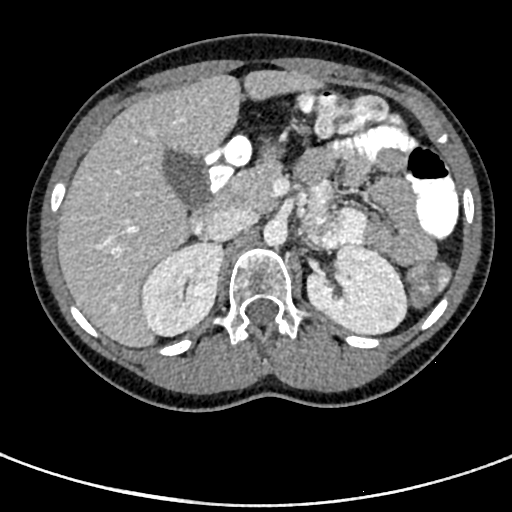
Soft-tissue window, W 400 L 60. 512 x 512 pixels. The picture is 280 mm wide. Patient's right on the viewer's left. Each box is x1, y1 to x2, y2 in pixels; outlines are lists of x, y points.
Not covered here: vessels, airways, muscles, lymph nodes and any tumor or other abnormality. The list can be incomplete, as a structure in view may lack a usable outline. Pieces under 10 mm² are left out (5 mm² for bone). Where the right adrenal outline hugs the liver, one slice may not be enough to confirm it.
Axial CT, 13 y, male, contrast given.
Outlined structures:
| Label | Position |
|---|---|
| Spinal canal | x1=246 y1=298 x2=277 y2=323 |
| Liver | outline [225, 74, 234, 76, 240, 86, 238, 114, 229, 133, 204, 153, 166, 146, 159, 154, 161, 179, 186, 212, 189, 237, 157, 261, 139, 287, 139, 310, 156, 342, 142, 348, 120, 344, 102, 334, 83, 314, 62, 273, 58, 236, 68, 190, 95, 140, 124, 109, 139, 100]; x1=243 y1=70 x2=325 y2=101; 80.3 cm² |
| Gallbladder | x1=160 y1=148 x2=210 y2=211; 6.8 cm² |
| Pancreas | x1=234 y1=161 x2=283 y2=211; 5.2 cm² |
| Duodenum | outline [234, 175, 237, 179, 233, 183, 232, 194, 235, 201, 245, 209, 227, 208, 219, 211, 211, 220, 207, 231, 207, 238, 204, 240, 198, 239, 195, 237, 190, 229, 190, 215, 204, 208, 217, 195, 228, 180]; x1=254 y1=134 x2=286 y2=165; 5.7 cm² |
| Small intestine | outline [379, 124, 393, 124, 437, 150, 451, 171, 458, 196, 457, 222, 448, 237, 438, 243, 437, 256, 416, 259, 404, 268, 364, 244, 347, 243, 329, 250, 312, 241, 303, 225, 308, 191, 291, 168, 293, 159, 305, 150, 302, 139, 316, 145, 357, 134]; 51.8 cm² |
| Large intestine | outline [240, 133, 245, 135, 251, 144, 251, 157, 246, 164, 233, 172, 214, 194, 212, 191, 209, 171, 205, 158, 227, 140]; outline [322, 89, 335, 90, 349, 98, 364, 95, 380, 96, 387, 101, 389, 113, 397, 112, 401, 115, 407, 129, 391, 122, 382, 122, 347, 135, 315, 139, 303, 137, 292, 125, 292, 104, 299, 94]; x1=405 y1=260 x2=453 y2=309; 22.0 cm² |
| Right kidney | outline [198, 243, 217, 244, 223, 250, 213, 303, 205, 316, 190, 328, 175, 335, 161, 336, 151, 329, 144, 315, 142, 286, 150, 272, 165, 257]; 16.8 cm² |
| Left kidney | outline [348, 245, 363, 247, 379, 255, 393, 267, 401, 280, 407, 311, 403, 319, 385, 333, 368, 335, 351, 331, 325, 315, 308, 299, 308, 276, 312, 273, 334, 276, 335, 255]; 19.0 cm² |
| Bones | x1=51 y1=184 x2=64 y2=210; x1=71 y1=307 x2=97 y2=335; x1=160 y1=339 x2=190 y2=355; outline [257, 248, 270, 250, 280, 257, 290, 279, 291, 301, 300, 319, 295, 337, 292, 338, 287, 332, 282, 333, 279, 330, 279, 324, 275, 320, 279, 306, 268, 297, 255, 298, 244, 308, 249, 320, 244, 328, 247, 336, 233, 344, 226, 327, 214, 321, 217, 318, 224, 319, 230, 311, 230, 282, 236, 262, 244, 253]; x1=346 y1=335 x2=378 y2=348; x1=422 y1=299 x2=447 y2=328; x1=463 y1=189 x2=473 y2=222 |
| Skin surface | outline [252, 32, 331, 40, 368, 50, 398, 64, 424, 82, 455, 115, 477, 149, 489, 178, 495, 212, 495, 237, 487, 279, 475, 306, 449, 342, 416, 375, 396, 389, 363, 403, 345, 407, 314, 407, 266, 397, 217, 411, 175, 411, 146, 403, 105, 381, 70, 348, 42, 308, 32, 282, 26, 249, 30, 196, 44, 161, 80, 107, 109, 80, 157, 54, 199, 40] |